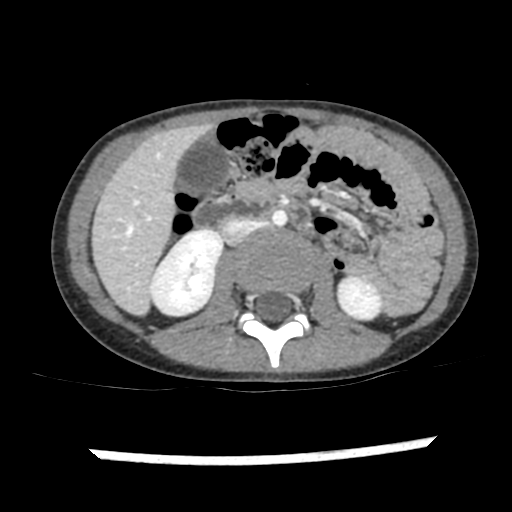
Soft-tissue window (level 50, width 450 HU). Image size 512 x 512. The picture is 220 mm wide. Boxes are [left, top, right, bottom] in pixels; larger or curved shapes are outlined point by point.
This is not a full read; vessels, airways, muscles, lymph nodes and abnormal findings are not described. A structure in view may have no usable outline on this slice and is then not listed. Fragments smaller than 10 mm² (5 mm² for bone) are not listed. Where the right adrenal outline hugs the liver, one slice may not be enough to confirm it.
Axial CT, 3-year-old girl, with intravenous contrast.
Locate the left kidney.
At [337, 277, 381, 319]; area 2.8 cm².
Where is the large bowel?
At [171, 188, 200, 239]; outline 269,112 293,114 301,122 277,149 273,173 267,177 251,177 216,139 215,128 223,120 239,116 256,119; outline 316,214 327,215 337,220 362,241 366,247 363,259 344,269 336,270 333,267 328,254 320,244 312,226 312,218; area 11.9 cm².
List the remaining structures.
- Vertebral canal: [255, 293, 290, 320]
- Liver: outline 206,124 213,125 187,144 175,160 169,237 151,273 147,310 136,315 111,297 98,273 92,247 98,203 116,171 145,141 168,130; area 20.2 cm²
- Gallbladder: [176, 141, 229, 190]; area 3.9 cm²
- Duodenum: [194, 194, 280, 228]; area 3.4 cm²
- Small bowel: outline 318,124 351,126 376,136 402,156 427,190 439,217 444,246 439,256 439,278 418,311 400,316 386,315 380,289 371,280 348,273 359,263 372,267 377,265 387,226 353,191 336,184 324,184 306,196 305,203 310,213 306,231 297,229 288,216 286,206 289,197 285,192 260,198 238,192 237,186 243,181 271,178 276,172 279,150 286,140 302,127; area 30.9 cm²
- Right kidney: outline 199,230 211,230 222,241 222,250 214,269 211,293 194,311 182,315 166,314 152,299 152,278 175,244 186,235; area 8.0 cm²
- Bone: outline 246,313 250,313 254,320 271,330 277,330 285,324 291,321 295,321 296,320 294,317 298,314 302,314 306,317 308,327 303,329 303,333 300,336 291,337 284,343 279,352 278,365 273,367 270,361 270,357 263,344 255,336 250,335 244,331 244,323 242,321 241,322 240,319
- Body surface (skin): outline 224,100 317,100 354,106 403,124 439,153 458,179 471,208 477,235 477,268 463,309 433,344 399,365 350,379 233,383 184,379 148,369 114,353 82,327 60,293 51,258 56,211 76,167 95,142 127,121 175,106